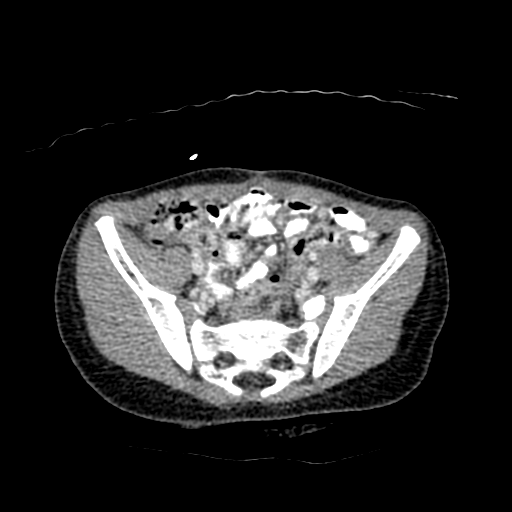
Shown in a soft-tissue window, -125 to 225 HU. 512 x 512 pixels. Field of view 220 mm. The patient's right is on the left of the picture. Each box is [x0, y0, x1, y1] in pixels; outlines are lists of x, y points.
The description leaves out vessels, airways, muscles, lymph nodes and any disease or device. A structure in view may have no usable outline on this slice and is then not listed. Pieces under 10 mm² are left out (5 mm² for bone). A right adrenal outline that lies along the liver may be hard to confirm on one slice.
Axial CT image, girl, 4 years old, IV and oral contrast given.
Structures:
[{"structure": "large intestine", "location": ["outline 171,196 190,196 197,199 205,221 216,238 215,243 210,248 200,249 185,243 171,247 153,247 143,242 142,228 148,214 160,200", "outline 322,223 329,226 340,226 342,229 340,239 327,247 310,252 299,278 291,288 275,297 253,305 243,305 239,298 243,289 259,281 276,267 293,237 310,232"], "area": "10.8 cm²"},
{"structure": "small intestine", "location": ["outline 253,185 280,195 350,208 372,229 375,244 361,257 352,257 344,248 342,227 332,220 321,219 293,233 271,267 261,277 242,284 229,303 222,306 199,285 204,274 203,254 218,241 206,217 204,202 235,198"], "area": "18.0 cm²"},
{"structure": "bones", "location": ["outline 103,216 113,218 121,244 139,272 150,284 174,299 174,304 183,318 186,340 192,357 188,370 180,365 166,349 142,301 110,259 95,224", "outline 318,295 324,297 324,305 322,311 310,320 316,324 318,332 309,347 306,363 297,363 288,354 277,351 262,359 257,369 242,369 231,378 231,382 241,390 238,395 223,387 214,387 201,374 202,365 227,369 246,361 228,350 211,359 199,360 190,336 191,327 197,319 210,327 244,320 267,320 297,327 308,321 302,306", "[261, 367, 304, 396]", "outline 404,226 409,226 415,231 419,242 369,297 333,363 320,375 314,376 313,367 318,342 332,312 334,298 355,293 374,275 391,253"]},
{"structure": "skin surface", "location": ["outline 212,167 306,172 407,202 428,218 445,253 449,297 428,369 414,389 381,407 334,415 292,431 275,431 252,424 187,428 153,421 109,403 84,380 64,346 54,305 56,271 75,221 87,206 109,194"]}]